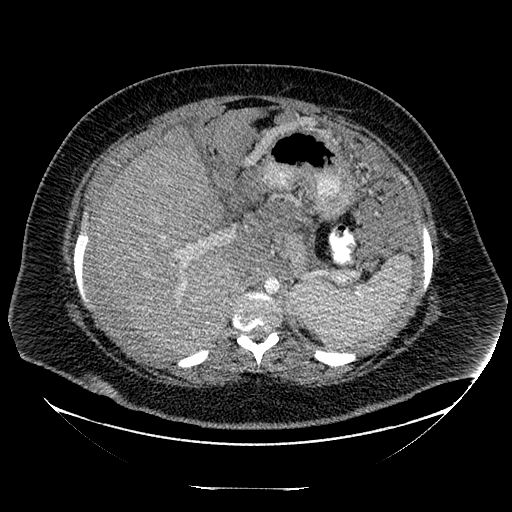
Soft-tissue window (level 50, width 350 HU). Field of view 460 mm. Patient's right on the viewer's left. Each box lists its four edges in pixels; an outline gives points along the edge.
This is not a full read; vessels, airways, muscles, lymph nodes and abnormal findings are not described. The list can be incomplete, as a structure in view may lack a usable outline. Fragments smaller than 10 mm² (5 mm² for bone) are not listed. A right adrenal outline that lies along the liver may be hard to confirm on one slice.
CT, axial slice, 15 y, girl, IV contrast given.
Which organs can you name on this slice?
Spinal canal, liver, spleen, stomach, pancreas, duodenum and large intestine.
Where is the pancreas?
At left=279, top=231, right=309, bottom=273.
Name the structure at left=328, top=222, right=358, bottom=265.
Large intestine.
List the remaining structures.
Spinal canal: left=250, top=326, right=266, bottom=341
Liver: outline (179, 123) (197, 146) (198, 158) (226, 218) (265, 248) (274, 267) (267, 277) (234, 297) (226, 324) (210, 345) (187, 355) (169, 357) (142, 345) (109, 299) (98, 268) (96, 230) (105, 198) (121, 172) (139, 153); outline (211, 106) (225, 106) (232, 110) (255, 107) (263, 111) (251, 122) (250, 126) (255, 131) (255, 138) (248, 145) (239, 161) (236, 169) (238, 175) (234, 183) (227, 187) (221, 186) (213, 175) (196, 120) (196, 116) (201, 111)
Spleen: outline (395, 254) (406, 255) (412, 260) (414, 269) (410, 288) (396, 314) (372, 337) (349, 347) (331, 348) (319, 340) (291, 309) (289, 293) (299, 282) (321, 279) (344, 290) (357, 290)
Stomach: outline (298, 129) (315, 130) (331, 140) (350, 175) (354, 189) (352, 199) (333, 217) (321, 217) (305, 189) (298, 183) (287, 189) (261, 191) (241, 180) (243, 173) (266, 152) (276, 138)
Duodenum: left=226, top=182, right=261, bottom=210
Skeleton: outline (80, 236) (86, 236) (88, 239) (82, 257) (83, 296) (77, 282) (74, 267) (75, 248); outline (202, 350) (206, 350) (208, 354) (206, 358) (200, 363) (186, 367) (179, 365) (179, 362) (181, 360); outline (235, 315) (237, 318) (239, 317) (238, 321) (243, 326) (247, 326) (251, 321) (257, 318) (263, 323) (261, 325) (259, 323) (249, 330) (243, 330) (234, 325) (233, 319); outline (274, 332) (276, 333) (278, 340) (275, 344) (262, 354) (260, 363) (257, 362) (254, 354) (249, 349) (243, 347) (237, 341) (237, 339) (241, 335) (245, 335) (255, 344) (260, 344) (270, 334); left=248, top=294, right=269, bottom=299; left=315, top=350, right=354, bottom=366; left=423, top=229, right=432, bottom=287
Outer skin contour: outline (210, 64) (288, 64) (335, 72) (385, 93) (421, 124) (455, 174) (506, 293) (506, 308) (494, 350) (472, 382) (449, 383) (389, 407) (317, 427) (207, 429) (172, 423) (126, 409) (28, 362) (20, 354) (9, 322) (9, 305) (21, 264) (31, 205) (61, 143) (90, 109) (126, 86) (165, 72)